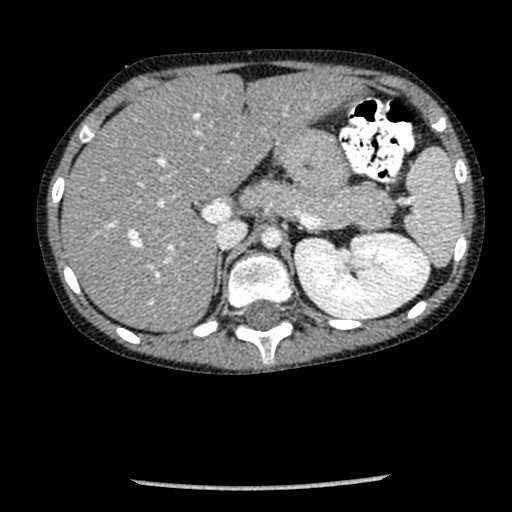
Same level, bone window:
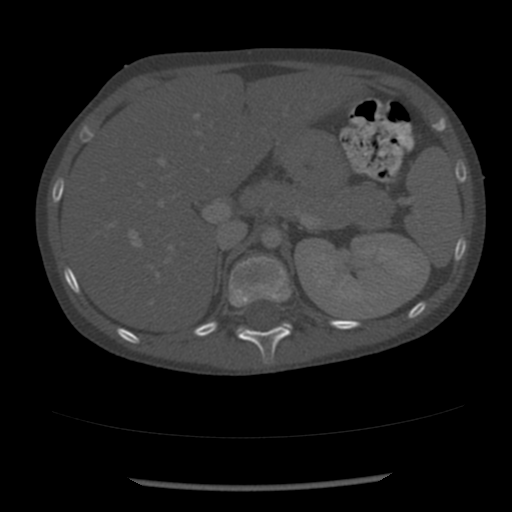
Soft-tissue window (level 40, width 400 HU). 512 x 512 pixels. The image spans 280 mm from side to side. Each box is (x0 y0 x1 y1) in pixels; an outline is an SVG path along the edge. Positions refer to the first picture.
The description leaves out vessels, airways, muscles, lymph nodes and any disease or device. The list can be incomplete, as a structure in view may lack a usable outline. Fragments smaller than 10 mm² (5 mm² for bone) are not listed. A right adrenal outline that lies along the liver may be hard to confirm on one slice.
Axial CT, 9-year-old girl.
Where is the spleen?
Outline M428 147H438L446 154L460 205L456 242L448 262L441 267L432 262L404 223V218L412 211V198L406 185V177L418 155Z.
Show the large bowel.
Outline M365 97L382 101L396 98L411 113L414 144L404 155L398 179L394 183H382L366 175L355 174L340 141L339 133L349 122V104Z.
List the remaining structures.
Vertebral canal: (246 300 277 328)
Liver: outline M303 72L352 80L372 92L336 107L311 123L286 131L229 195L191 204L190 207L205 222L212 224L216 232L212 289L201 317L181 329L154 331L123 323L95 304L66 257L61 238V215L70 173L100 129L137 97L173 80L231 73L241 78L245 89L255 80Z; (230 201 239 212)
Stomach: outline M299 128L322 130L333 135L338 141L349 169L348 181L340 191L330 195L308 191L298 185L284 169L278 157V143L285 134Z
Pancreas: outline M266 179L279 180L321 197L333 196L350 186H372L386 193L395 203L391 225L375 230H363L354 224L321 229L318 227L321 220L313 214H301L294 219H288L267 207L243 208L238 200L241 192L250 184Z
Right adrenal: (214 251 220 294)
Left adrenal: (305 230 320 233)
Left kidney: outline M380 232L403 236L425 254L429 272L422 288L396 309L376 317L341 318L324 311L306 294L300 283L294 262L296 245L303 239L317 237L328 240L337 250H349L355 236Z
Bone: (52 178 64 202); (64 267 79 292); (80 126 93 142); (117 328 139 343); (194 321 216 336); (229 256 290 306); outline M284 322L290 324V333L280 339L276 344L272 358L270 359V337L261 336L259 338V341L264 348L265 356L267 358L266 362L264 361L259 348L253 342L239 338L236 333V331L240 327L266 332L272 328L281 325Z; (330 319 359 329); (408 302 425 318); (432 118 445 130); (454 237 466 260); (455 160 466 182)
Body surface (skin): outline M260 48L346 50L379 56L413 73L452 110L471 142L483 182V241L469 286L454 309L418 337L374 353L318 365L245 375L195 373L143 363L103 348L82 334L67 317L44 266L36 226V205L42 174L52 151L104 85L138 60L172 53Z